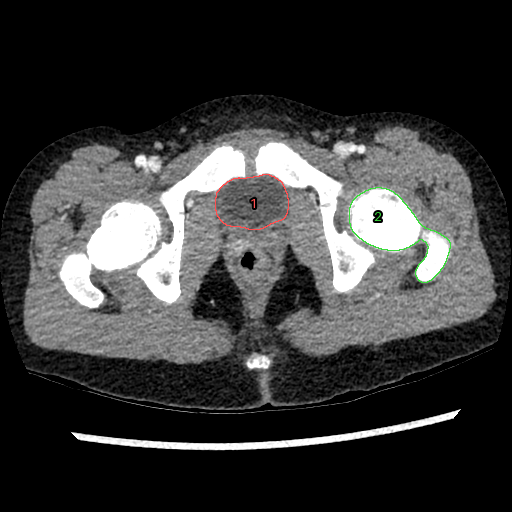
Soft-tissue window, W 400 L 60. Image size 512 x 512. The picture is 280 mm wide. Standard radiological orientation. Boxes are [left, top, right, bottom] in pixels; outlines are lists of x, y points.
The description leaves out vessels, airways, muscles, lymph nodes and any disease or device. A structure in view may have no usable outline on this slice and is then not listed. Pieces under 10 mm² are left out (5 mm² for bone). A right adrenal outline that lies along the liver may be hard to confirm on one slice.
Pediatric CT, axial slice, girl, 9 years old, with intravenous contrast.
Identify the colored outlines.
1: urinary bladder
2: left proximal femur
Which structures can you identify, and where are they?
[{"structure": "right proximal femur", "location": ["outline 124,200 137,200 148,205 159,219 161,237 153,250 136,263 108,271 101,271 92,265 89,269 90,281 103,293 104,298 98,306 90,307 70,295 60,278 60,267 69,254 86,248 104,212"], "area": "about 16.4 cm² on this slice"},
{"structure": "urinary bladder", "location": ["outline 262,174 269,174 282,182 288,198 285,217 260,229 248,229 223,223 215,210 215,197 219,188 233,178"], "area": "about 10.0 cm² on this slice"},
{"structure": "rectum", "location": ["[237, 247, 271, 283]"], "area": "about 2.9 cm² on this slice"},
{"structure": "left proximal femur", "location": ["outline 375,187 393,191 423,226 449,240 450,248 446,261 431,280 421,282 415,275 415,270 426,255 428,247 421,239 404,249 387,250 366,243 352,231 349,223 349,207 352,200 365,190"], "area": "about 14.1 cm² on this slice"},
{"structure": "other bones", "location": ["outline 222,146 230,146 243,155 245,173 228,179 212,191 193,189 184,196 183,243 179,266 180,293 174,301 166,302 155,296 137,273 140,262 146,257 152,257 163,243 169,243 173,237 174,227 161,197 189,175 214,150", "[249, 357, 268, 367]", "outline 271,142 284,144 311,166 340,184 341,190 336,198 333,215 334,227 339,233 346,232 352,237 355,235 355,241 373,256 372,263 360,280 347,291 337,290 332,282 332,259 324,236 317,190 311,185 293,187 271,173 256,171 258,151"]},
{"structure": "outer skin contour", "location": ["outline 244,94 278,96 341,115 386,111 416,114 446,125 478,151 497,181 510,219 510,293 498,333 488,346 375,389 299,407 236,412 179,409 114,399 70,381 39,375 26,365 1,299 0,271 1,213 25,166 54,141 83,129 105,126 138,132 204,102"]}]